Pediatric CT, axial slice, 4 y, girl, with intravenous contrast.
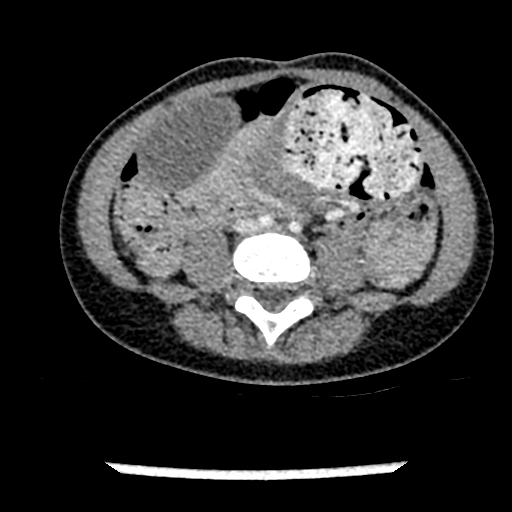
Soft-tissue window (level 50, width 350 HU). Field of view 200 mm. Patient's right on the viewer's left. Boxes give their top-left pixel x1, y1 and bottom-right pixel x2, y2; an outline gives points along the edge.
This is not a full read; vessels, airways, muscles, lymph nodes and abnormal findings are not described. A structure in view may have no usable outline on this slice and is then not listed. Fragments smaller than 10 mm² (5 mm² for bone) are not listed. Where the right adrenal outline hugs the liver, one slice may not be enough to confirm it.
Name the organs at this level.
Large bowel, bladder, small bowel and rectum.
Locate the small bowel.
Outline [266, 119, 268, 121, 250, 138, 244, 150, 242, 167, 245, 177, 258, 193, 269, 200, 306, 210, 311, 217, 310, 221, 304, 223, 269, 214, 254, 214, 239, 217, 224, 228, 198, 227, 193, 214, 173, 195, 206, 178, 219, 164, 240, 129]; outline [424, 160, 433, 173, 437, 188, 437, 223, 432, 256, 423, 274, 413, 283, 400, 288, 379, 286, 366, 277, 359, 251, 327, 236, 323, 229, 364, 206, 391, 202, 410, 192, 420, 180].
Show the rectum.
Outline [274, 121, 281, 121, 286, 125, 283, 146, 286, 164, 305, 178, 325, 187, 329, 191, 325, 200, 312, 205, 286, 203, 262, 194, 249, 181, 244, 169, 246, 150, 256, 134].
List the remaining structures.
- Large bowel: outline [133, 153, 137, 157, 143, 182, 155, 193, 186, 210, 193, 218, 193, 226, 183, 243, 181, 265, 175, 274, 165, 279, 158, 279, 141, 270, 124, 251, 115, 230, 113, 205, 116, 182, 125, 160]; outline [277, 76, 298, 83, 326, 81, 354, 86, 396, 106, 413, 124, 422, 146, 421, 168, 415, 183, 393, 199, 365, 202, 337, 196, 326, 185, 295, 170, 285, 153, 288, 124, 271, 117, 243, 123, 232, 97, 236, 90, 259, 85]
- Bladder: outline [207, 97, 229, 100, 237, 112, 235, 128, 221, 157, 208, 174, 183, 189, 165, 191, 150, 185, 143, 177, 139, 163, 139, 148, 144, 134, 166, 112]
- Bone: outline [265, 233, 289, 236, 302, 247, 309, 260, 310, 267, 305, 278, 294, 282, 254, 281, 244, 277, 235, 268, 233, 259, 238, 246, 246, 238]; outline [244, 295, 252, 297, 267, 312, 274, 314, 279, 313, 290, 302, 301, 297, 309, 300, 313, 308, 309, 314, 292, 323, 281, 332, 271, 344, 269, 344, 260, 328, 247, 315, 236, 309, 236, 301]
- Body surface (skin): outline [329, 52, 363, 58, 395, 77, 444, 121, 473, 161, 491, 209, 494, 246, 487, 281, 467, 318, 444, 342, 405, 365, 370, 376, 298, 387, 250, 385, 199, 375, 148, 359, 107, 336, 89, 318, 74, 294, 64, 268, 59, 238, 64, 193, 76, 163, 91, 141, 135, 102, 196, 66, 224, 58, 279, 61]